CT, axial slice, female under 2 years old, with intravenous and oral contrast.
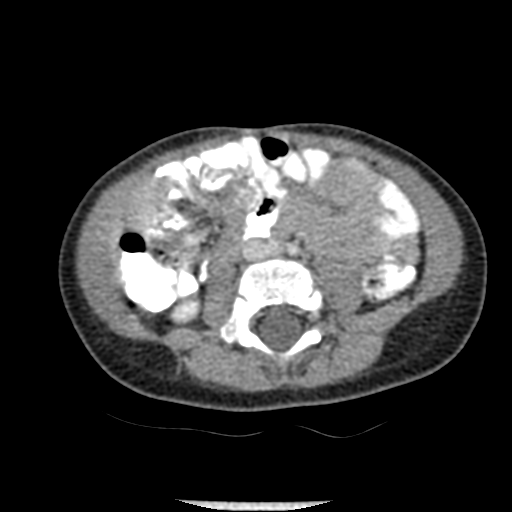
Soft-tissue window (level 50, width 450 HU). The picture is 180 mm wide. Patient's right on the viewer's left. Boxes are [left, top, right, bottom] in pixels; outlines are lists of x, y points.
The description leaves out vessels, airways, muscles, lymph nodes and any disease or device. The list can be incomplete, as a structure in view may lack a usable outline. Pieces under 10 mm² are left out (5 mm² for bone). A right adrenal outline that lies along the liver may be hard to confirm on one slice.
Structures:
- Small intestine: [258, 133, 329, 184]; outline 381,172 399,185 420,217 424,245 420,256 414,260 407,259 389,244 366,210 374,177; 6.9 cm²
- Large intestine: outline 235,137 251,138 260,157 277,168 283,177 286,209 278,228 267,240 200,284 187,297 160,309 145,307 131,297 117,277 116,234 123,215 145,181 161,166 206,145; [362, 255, 414, 301]; 26.2 cm²
- Right kidney: [170, 300, 199, 323]
- Bones: outline 268,260 291,261 306,269 312,280 312,289 321,295 319,306 314,310 304,309 284,300 259,308 248,319 247,327 268,351 244,346 236,339 226,341 220,329 228,322 236,298 245,299 238,291 244,272 249,266; [289, 330, 320, 353]
- Skin surface: outline 311,122 348,126 403,148 444,178 468,206 484,243 486,286 479,317 462,348 430,374 385,391 336,403 259,412 221,411 171,403 138,393 111,377 82,343 66,311 59,286 58,262 64,234 86,192 105,172 126,157 178,132 209,126 271,129